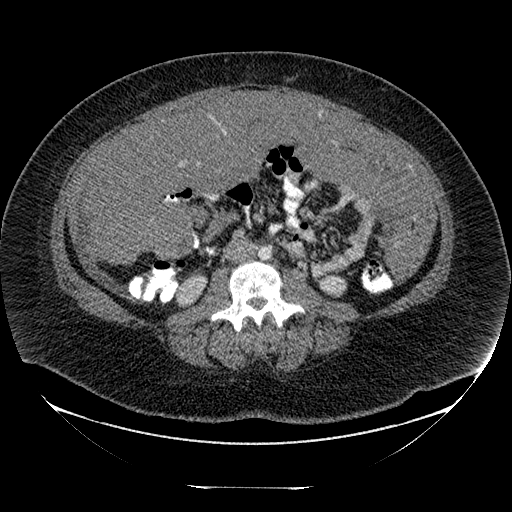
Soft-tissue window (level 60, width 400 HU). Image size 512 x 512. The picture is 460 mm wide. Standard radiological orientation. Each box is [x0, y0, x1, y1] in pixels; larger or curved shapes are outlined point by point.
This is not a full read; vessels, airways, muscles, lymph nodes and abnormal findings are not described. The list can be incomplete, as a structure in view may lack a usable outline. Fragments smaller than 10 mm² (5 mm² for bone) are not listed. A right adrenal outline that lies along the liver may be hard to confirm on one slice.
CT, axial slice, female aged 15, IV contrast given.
Structures:
[{"structure": "large intestine", "location": ["[129, 258, 187, 302]", "[361, 258, 395, 295]"]},
{"structure": "small intestine", "location": ["[162, 186, 194, 205]", "outline 193,228 197,231 199,235 201,245 215,245 218,247 218,253 215,256 205,256 192,246", "[199, 190, 219, 201]", "outline 242,180 248,181 252,185 255,192 254,202 251,209 251,220 254,228 253,229 249,229 247,227 244,212 241,205 237,201 231,199 225,194 225,190 227,188", "outline 279,143 293,144 306,179 316,178 320,182 318,189 309,191 304,197 298,211 310,223 316,237 310,249 319,260 329,258 348,245 346,237 360,217 360,212 350,204 328,215 321,217 319,214 321,209 334,203 343,194 344,187 357,191 373,210 373,227 365,253 349,267 313,279 305,260 294,259 269,238 267,224 282,221 286,217 282,204 282,181 271,173 264,162 269,148"]},
{"structure": "right kidney", "location": ["[176, 274, 206, 306]"]},
{"structure": "left kidney", "location": ["[319, 275, 347, 295]"]},
{"structure": "skeleton", "location": ["outline 253,262 272,267 280,278 280,298 287,304 299,305 303,311 293,312 282,321 280,326 270,311 264,314 259,324 247,315 243,318 242,326 238,331 228,319 217,318 213,320 211,316 231,305 230,278 233,272 239,267 with a hole 257,295 268,300 260,310 255,310 246,303 248,299"]},
{"structure": "outer skin contour", "location": ["outline 252,50 311,54 371,72 427,106 459,142 492,199 511,261 511,287 502,325 492,354 476,377 439,389 421,391 391,409 337,423 289,425 258,417 226,423 192,423 123,409 23,359 2,297 2,215 20,173 42,139 79,102 122,76 184,56"]}]